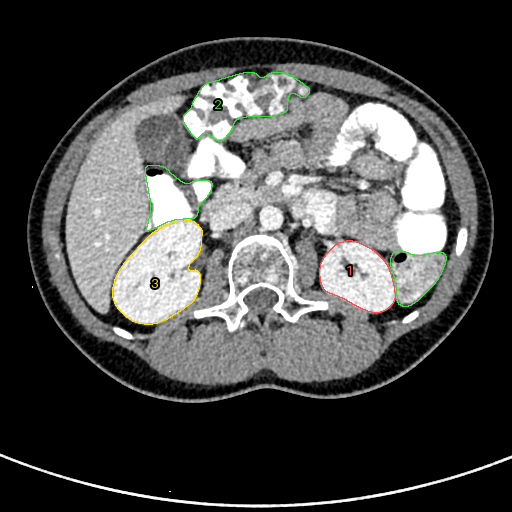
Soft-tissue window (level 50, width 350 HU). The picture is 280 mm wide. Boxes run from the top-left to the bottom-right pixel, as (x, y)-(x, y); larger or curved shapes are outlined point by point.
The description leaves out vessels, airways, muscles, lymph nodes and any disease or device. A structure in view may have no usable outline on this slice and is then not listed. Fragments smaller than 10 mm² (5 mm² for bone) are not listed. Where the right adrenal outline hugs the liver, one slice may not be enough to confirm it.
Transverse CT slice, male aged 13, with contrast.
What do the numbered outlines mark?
1: left kidney
2: large intestine
3: right kidney
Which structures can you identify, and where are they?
| Organ or tissue | Where |
|---|---|
| Liver | outline (171, 95) (182, 95) (185, 99) (173, 110) (141, 115) (131, 130) (133, 147) (142, 167) (148, 213) (140, 236) (113, 274) (108, 309) (104, 313) (99, 312) (80, 291) (70, 267) (66, 246) (66, 213) (70, 194) (91, 148) (117, 118) (137, 106); 33.4 cm² |
| Right kidney | outline (184, 220) (194, 221) (202, 230) (200, 250) (188, 267) (200, 274) (194, 300) (157, 323) (132, 321) (117, 308) (112, 297) (119, 269) (152, 232) (171, 222); 20.2 cm² |
| Gallbladder | (133, 112)-(184, 163); 6.5 cm² |
| Large intestine | outline (147, 165) (163, 166) (185, 183) (195, 180) (211, 181) (211, 190) (198, 206) (197, 215) (194, 218) (175, 219) (145, 231) (150, 213) (150, 199) (145, 176) (145, 167); outline (243, 72) (254, 72) (260, 77) (271, 72) (283, 72) (307, 86) (309, 93) (305, 97) (291, 93) (287, 110) (283, 113) (237, 119) (221, 141) (206, 133) (196, 139) (184, 124) (183, 115) (191, 107) (198, 91) (208, 82); (390, 250)-(446, 306); 30.3 cm² |
| Small intestine | outline (317, 91) (340, 96) (356, 107) (363, 102) (381, 100) (404, 114) (418, 138) (434, 149) (446, 185) (446, 197) (441, 208) (448, 229) (442, 249) (414, 253) (395, 248) (384, 252) (352, 237) (319, 234) (307, 217) (295, 220) (289, 211) (294, 196) (309, 186) (343, 192) (372, 190) (374, 184) (362, 177) (285, 169) (270, 170) (253, 180) (237, 177) (183, 179) (180, 176) (202, 136) (206, 135) (220, 144) (238, 121) (280, 116) (289, 110) (291, 96) (303, 100); 71.9 cm² |
| Duodenum | outline (233, 180) (242, 180) (275, 186) (284, 193) (290, 200) (290, 203) (249, 204) (241, 201) (231, 201) (219, 205) (209, 216) (203, 217) (201, 215) (203, 205) (214, 196) (216, 190) (222, 184); 5.0 cm² |
| Spinal canal | (245, 287)-(276, 312) |
| Left kidney | outline (346, 240) (356, 241) (371, 248) (387, 264) (395, 292) (394, 301) (387, 309) (380, 312) (367, 311) (323, 289) (319, 276) (320, 263) (336, 243); 12.0 cm² |
| Bones | (114, 328)-(131, 338); outline (253, 235) (276, 239) (293, 265) (292, 283) (296, 294) (305, 300) (326, 302) (327, 308) (307, 311) (295, 321) (289, 321) (273, 308) (279, 300) (278, 294) (269, 287) (259, 285) (244, 295) (243, 302) (248, 310) (233, 330) (228, 328) (226, 320) (221, 316) (195, 317) (196, 310) (218, 306) (227, 300) (230, 292) (228, 268) (232, 253) (241, 241); (403, 311)-(418, 322); (456, 228)-(466, 254) |
| Skin surface | outline (236, 36) (311, 40) (378, 62) (418, 86) (451, 115) (469, 139) (485, 171) (493, 202) (493, 243) (485, 276) (471, 306) (455, 328) (422, 361) (394, 381) (371, 391) (320, 399) (260, 389) (202, 403) (151, 397) (119, 383) (99, 369) (56, 324) (36, 285) (26, 239) (28, 210) (40, 172) (66, 131) (107, 90) (149, 62) (192, 44) |